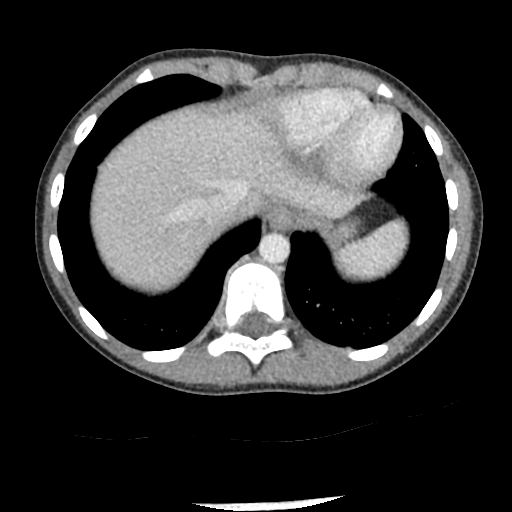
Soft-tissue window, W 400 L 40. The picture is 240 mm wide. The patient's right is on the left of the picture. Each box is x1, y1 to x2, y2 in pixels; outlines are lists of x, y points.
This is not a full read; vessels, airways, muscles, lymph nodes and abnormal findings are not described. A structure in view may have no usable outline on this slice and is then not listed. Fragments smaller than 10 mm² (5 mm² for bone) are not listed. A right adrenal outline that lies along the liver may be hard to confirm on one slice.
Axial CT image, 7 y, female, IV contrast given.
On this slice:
Spinal canal at x1=238 y1=311 x2=269 y2=337. Right lung: outline [174, 74, 194, 76, 215, 85, 218, 91, 210, 97, 189, 101, 148, 117, 117, 140, 95, 165, 87, 200, 87, 228, 99, 265, 120, 288, 146, 300, 157, 300, 179, 290, 192, 277, 209, 250, 231, 232, 249, 222, 257, 222, 259, 240, 226, 269, 219, 298, 209, 318, 188, 341, 168, 349, 141, 349, 113, 335, 80, 300, 66, 270, 58, 236, 58, 214, 68, 169, 98, 119, 129, 90]. Left lung: outline [405, 115, 421, 129, 435, 157, 445, 189, 447, 235, 437, 280, 419, 312, 384, 341, 368, 347, 354, 347, 350, 343, 337, 345, 315, 335, 296, 314, 288, 298, 286, 269, 292, 253, 290, 240, 297, 232, 314, 236, 323, 246, 333, 275, 351, 288, 375, 286, 399, 271, 412, 251, 414, 223, 378, 186, 387, 178, 402, 149]. Heart at outline [326, 85, 366, 90, 391, 102, 401, 114, 399, 151, 386, 171, 365, 187, 338, 185, 299, 163, 284, 149, 256, 103, 257, 94, 268, 87]. Esophagus: x1=267 y1=205 x2=297 y2=232. Liver at outline [245, 91, 252, 93, 253, 103, 263, 121, 283, 151, 299, 166, 334, 186, 371, 190, 376, 195, 333, 221, 318, 219, 282, 202, 271, 203, 218, 237, 190, 274, 170, 292, 148, 297, 120, 285, 102, 264, 90, 232, 89, 204, 98, 166, 117, 143, 154, 116, 186, 104]. Spleen: outline [399, 216, 406, 218, 410, 230, 409, 246, 399, 263, 384, 276, 371, 281, 349, 283, 342, 279, 334, 266, 333, 252]. The stomach is at x1=331 y1=215 x2=364 y2=245. Bones at x1=49 y1=235 x2=62 y2=271; x1=50 y1=174 x2=63 y2=206; x1=74 y1=115 x2=95 y2=143; x1=79 y1=307 x2=106 y2=338; x1=137 y1=69 x2=152 y2=82; x1=143 y1=348 x2=183 y2=362; outline [278, 330, 285, 331, 283, 334, 290, 341, 291, 345, 287, 348, 266, 353, 257, 363, 253, 362, 244, 353, 237, 350, 227, 350, 215, 356, 208, 351, 209, 344, 220, 338, 226, 332, 237, 333, 256, 340, 263, 336, 270, 336]; outline [248, 263, 261, 264, 276, 275, 280, 287, 283, 315, 280, 320, 276, 321, 252, 304, 251, 308, 230, 326, 226, 321, 225, 312, 228, 282, 236, 269]; x1=349 y1=345 x2=387 y2=360; x1=377 y1=84 x2=391 y2=97; x1=416 y1=289 x2=441 y2=325; x1=425 y1=126 x2=442 y2=155; x1=446 y1=180 x2=458 y2=209; x1=446 y1=229 x2=457 y2=259. Skin surface at outline [189, 48, 263, 55, 331, 54, 371, 64, 391, 74, 414, 92, 456, 139, 473, 169, 481, 195, 483, 218, 479, 252, 465, 295, 450, 320, 423, 349, 402, 365, 369, 383, 334, 393, 191, 393, 150, 381, 116, 364, 88, 343, 64, 316, 46, 285, 36, 252, 36, 197, 44, 168, 72, 119, 121, 72, 146, 56].